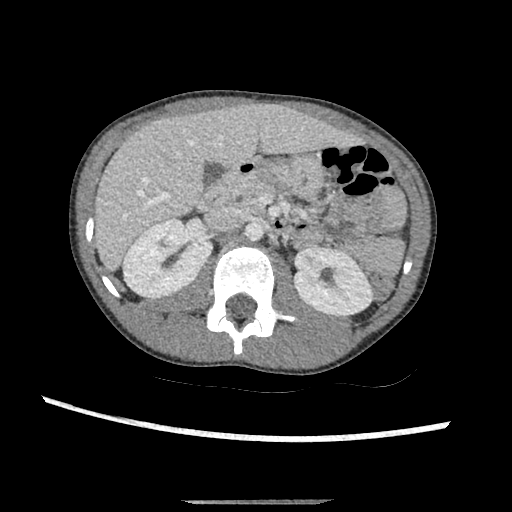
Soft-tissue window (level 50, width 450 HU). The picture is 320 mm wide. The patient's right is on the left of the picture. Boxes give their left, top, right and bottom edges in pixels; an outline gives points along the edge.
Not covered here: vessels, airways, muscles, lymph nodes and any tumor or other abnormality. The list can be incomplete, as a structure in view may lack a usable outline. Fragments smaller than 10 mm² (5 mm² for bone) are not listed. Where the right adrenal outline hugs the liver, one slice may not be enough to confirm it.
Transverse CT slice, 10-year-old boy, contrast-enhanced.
Anatomy:
Liver at outline (266, 103) (286, 106) (354, 134) (365, 142) (285, 153) (256, 151) (227, 166) (217, 159) (205, 159) (199, 176) (201, 193) (193, 208) (186, 214) (167, 217) (147, 226) (129, 243) (118, 267) (113, 271) (109, 269) (101, 260) (96, 244) (95, 202) (102, 174) (121, 145) (141, 127) (166, 116). The right kidney is at outline (169, 219) (181, 221) (195, 240) (207, 239) (212, 244) (211, 251) (196, 276) (182, 288) (163, 297) (140, 295) (124, 280) (124, 256) (144, 231). Duodenum at outline (226, 176) (232, 183) (232, 185) (228, 189) (227, 195) (230, 207) (219, 206) (214, 207) (205, 213) (197, 213) (195, 211) (195, 208) (202, 196) (204, 189) (219, 184); outline (260, 206) (264, 208) (270, 216) (273, 217) (279, 218) (282, 216) (292, 216) (301, 218) (306, 222) (306, 227) (295, 237) (283, 237) (276, 233) (265, 220) (253, 214) (252, 210). Gallbladder: outline (209, 160) (216, 161) (222, 164) (225, 168) (225, 174) (222, 179) (217, 183) (205, 187) (202, 183) (202, 170) (204, 164). Stomach: outline (304, 152) (315, 153) (320, 164) (323, 185) (321, 193) (316, 199) (304, 199) (267, 179) (259, 177) (247, 178) (236, 183) (229, 179) (227, 174) (228, 169) (233, 164) (252, 156) (284, 158). Spinal canal at outline (239, 293) (251, 296) (255, 302) (255, 309) (253, 313) (245, 318) (237, 318) (233, 316) (228, 310) (228, 300) (230, 297). The pancreas is at outline (250, 179) (265, 180) (275, 185) (275, 195) (271, 196) (266, 193) (262, 194) (258, 198) (258, 205) (253, 208) (246, 209) (234, 207) (231, 204) (229, 197) (230, 189) (233, 186). Small intestine: outline (325, 185) (343, 198) (363, 197) (383, 187) (396, 187) (403, 191) (408, 208) (402, 230) (406, 247) (395, 277) (381, 272) (366, 276) (356, 260) (342, 249) (321, 244) (293, 249) (291, 241) (308, 227) (309, 216) (304, 209) (291, 204) (286, 196) (291, 194) (306, 201) (318, 200). Left kidney at outline (312, 246) (339, 250) (354, 260) (372, 291) (371, 302) (366, 308) (351, 315) (331, 315) (314, 309) (301, 299) (294, 287) (294, 275) (298, 270) (294, 259) (298, 252). The large intestine is at outline (361, 144) (369, 144) (385, 155) (398, 186) (382, 186) (369, 194) (354, 197) (339, 195) (329, 186) (319, 156) (320, 149) (330, 146); outline (373, 274) (387, 275) (392, 278) (395, 284) (389, 296) (383, 302) (380, 303) (375, 301) (375, 294) (370, 283) (370, 278). The bones are at left=86, top=219, right=93, bottom=241; left=102, top=276, right=118, bottom=296; outline (238, 247) (255, 248) (267, 256) (273, 274) (272, 309) (277, 314) (292, 316) (294, 319) (290, 321) (277, 317) (270, 335) (249, 335) (241, 341) (242, 350) (236, 354) (234, 341) (230, 335) (225, 331) (210, 330) (207, 327) (207, 318) (215, 299) (213, 288) (217, 263) (222, 255) with a hole (238, 292) (247, 293) (257, 302) (256, 318) (240, 332) (225, 318) (225, 302); left=404, top=262, right=411, bottom=273. Skin surface at outline (199, 90) (287, 94) (338, 104) (385, 130) (422, 170) (433, 196) (437, 221) (433, 255) (423, 289) (397, 323) (344, 363) (310, 375) (271, 373) (236, 365) (194, 367) (170, 363) (126, 338) (104, 314) (86, 286) (72, 254) (68, 222) (72, 182) (84, 153) (100, 132) (125, 114) (169, 96).